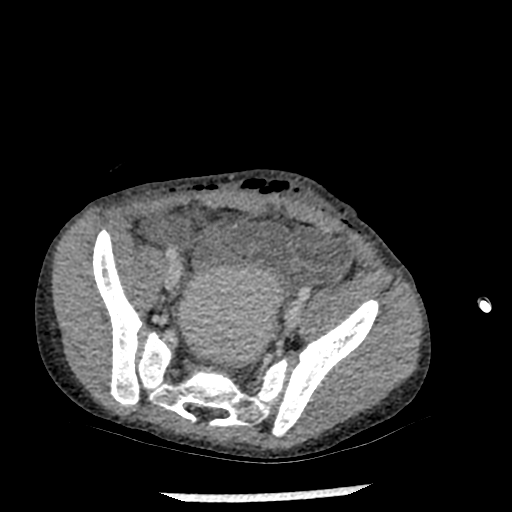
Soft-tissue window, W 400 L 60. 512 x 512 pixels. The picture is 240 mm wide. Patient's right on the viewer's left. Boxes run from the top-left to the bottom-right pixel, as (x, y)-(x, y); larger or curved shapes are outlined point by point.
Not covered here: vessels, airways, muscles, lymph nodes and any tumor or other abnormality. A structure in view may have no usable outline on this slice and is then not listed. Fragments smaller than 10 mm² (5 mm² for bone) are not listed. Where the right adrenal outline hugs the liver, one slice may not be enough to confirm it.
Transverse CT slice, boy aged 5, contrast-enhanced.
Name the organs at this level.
Small intestine, large intestine and urinary bladder.
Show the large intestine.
Outline (226, 264) (247, 264) (265, 269) (281, 280) (285, 290) (273, 336) (251, 363) (239, 367) (213, 363) (195, 354) (182, 339) (178, 326) (178, 306) (189, 280) (201, 272).
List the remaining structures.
Small intestine: outline (189, 209) (200, 209) (209, 220) (263, 220) (288, 227) (308, 226) (331, 232) (350, 243) (351, 259) (346, 272) (336, 282) (304, 285) (289, 292) (280, 276) (244, 260) (212, 234) (179, 249) (152, 241) (138, 230) (139, 222) (144, 219)
Urinary bladder: (191, 236)-(240, 271)
Bones: outline (102, 230) (105, 230) (110, 237) (114, 265) (123, 293) (141, 322) (136, 333) (138, 343) (134, 369) (138, 399) (134, 404) (122, 404) (111, 393) (113, 354) (111, 318) (93, 274) (94, 246); outline (151, 333) (155, 333) (170, 351) (162, 384) (181, 385) (199, 372) (214, 373) (230, 380) (241, 394) (254, 397) (262, 390) (268, 370) (285, 360) (287, 365) (282, 387) (271, 400) (260, 402) (268, 407) (268, 412) (252, 426) (211, 425) (210, 422) (215, 419) (227, 418) (229, 411) (222, 407) (184, 402) (183, 408) (195, 418) (192, 421) (153, 401) (150, 395) (155, 389) (146, 387) (142, 381) (139, 364); outline (369, 300) (374, 300) (378, 307) (365, 337) (325, 374) (295, 422) (281, 435) (274, 434) (279, 408) (292, 371) (300, 362) (299, 355) (309, 344) (338, 326)
Skin surface: outline (238, 172) (295, 174) (331, 191) (359, 215) (403, 264) (425, 308) (430, 357) (416, 394) (389, 419) (322, 451) (281, 459) (240, 457) (173, 443) (117, 425) (86, 411) (71, 400) (55, 383) (40, 354) (35, 327) (38, 279) (50, 245) (73, 216) (95, 200) (132, 186)